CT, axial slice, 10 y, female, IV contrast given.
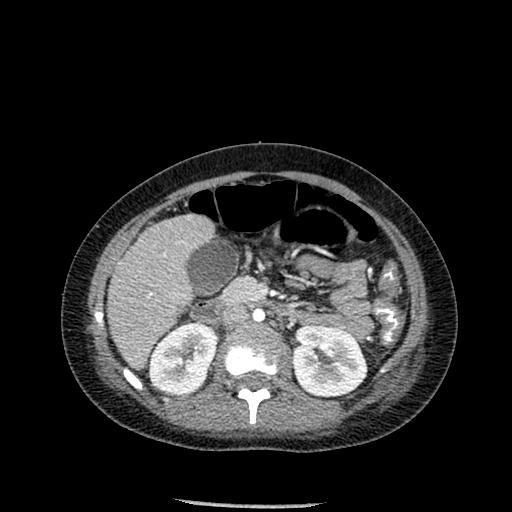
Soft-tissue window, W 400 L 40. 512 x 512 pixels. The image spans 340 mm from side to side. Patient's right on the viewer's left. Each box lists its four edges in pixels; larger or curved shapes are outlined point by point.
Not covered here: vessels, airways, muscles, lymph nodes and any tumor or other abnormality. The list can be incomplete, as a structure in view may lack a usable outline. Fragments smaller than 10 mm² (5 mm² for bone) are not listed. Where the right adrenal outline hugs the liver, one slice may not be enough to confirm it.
On this slice:
- Liver: outline (185, 215) (207, 219) (214, 231) (185, 257) (183, 269) (191, 293) (190, 302) (174, 324) (156, 339) (144, 365) (136, 370) (122, 355) (110, 330) (107, 313) (110, 282) (122, 256) (146, 230) (162, 221)
- Right kidney: outline (190, 323) (203, 324) (215, 332) (217, 341) (213, 358) (205, 379) (198, 389) (185, 394) (164, 393) (156, 388) (150, 379) (150, 358) (157, 345) (168, 334)
- Gallbladder: left=186, top=239, right=238, bottom=295
- Large bowel: outline (276, 178) (300, 180) (349, 198) (376, 219) (379, 225) (377, 238) (372, 243) (357, 241) (350, 222) (338, 211) (324, 205) (293, 209) (272, 226) (254, 233) (229, 231) (188, 207) (189, 196) (204, 188) (230, 183) (258, 183); left=371, top=258, right=405, bottom=349
- Duodenum: left=190, top=299, right=222, bottom=323; left=264, top=300, right=287, bottom=315
- Pancreas: left=220, top=277, right=266, bottom=301
- Vertebral canal: left=241, top=371, right=265, bottom=390
- Stomach: left=276, top=207, right=351, bottom=248
- Small bowel: outline (301, 254) (312, 254) (335, 262) (359, 259) (367, 262) (367, 300) (373, 329) (366, 339) (358, 341) (348, 330) (333, 325) (301, 324) (295, 319) (292, 315) (295, 310) (318, 313) (333, 313) (336, 310) (329, 299) (329, 294) (338, 282) (334, 279) (319, 277) (295, 265) (294, 258)
- Left kidney: outline (309, 325) (337, 328) (354, 338) (366, 364) (365, 376) (355, 388) (340, 395) (321, 396) (306, 391) (300, 385) (293, 365) (294, 351) (300, 344) (296, 332)
- Bone: left=95, top=312, right=102, bottom=321; left=124, top=370, right=141, bottom=388; outline (232, 347) (249, 349) (254, 357) (262, 358) (262, 362) (266, 367) (273, 366) (275, 370) (274, 372) (267, 373) (258, 369) (252, 369) (237, 375) (232, 374) (226, 368) (226, 360); outline (243, 388) (246, 388) (252, 392) (264, 388) (269, 392) (269, 397) (261, 400) (257, 405) (254, 423) (250, 422) (250, 411) (247, 401) (238, 396) (240, 390)
- Body surface (skin): outline (252, 142) (309, 146) (341, 156) (366, 169) (414, 211) (447, 266) (457, 306) (457, 335) (449, 367) (429, 402) (407, 423) (379, 439) (311, 453) (265, 449) (197, 451) (178, 447) (135, 433) (110, 419) (88, 398) (70, 369) (60, 326) (62, 293) (74, 255) (97, 220) (124, 194) (161, 170) (209, 150)